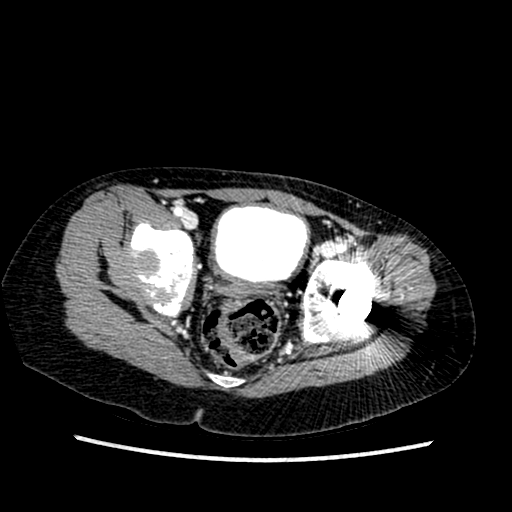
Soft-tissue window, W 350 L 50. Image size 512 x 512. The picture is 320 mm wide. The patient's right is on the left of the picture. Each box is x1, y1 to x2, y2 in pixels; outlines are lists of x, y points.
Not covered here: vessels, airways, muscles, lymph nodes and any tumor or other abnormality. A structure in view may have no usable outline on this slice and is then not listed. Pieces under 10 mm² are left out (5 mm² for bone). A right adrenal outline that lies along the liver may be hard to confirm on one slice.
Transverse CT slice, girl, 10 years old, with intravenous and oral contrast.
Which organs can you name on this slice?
Rectum and urinary bladder.
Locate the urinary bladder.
Outline [242, 203, 279, 206, 300, 214, 306, 220, 309, 227, 307, 253, 297, 274, 286, 283, 276, 286, 239, 283, 227, 279, 213, 266, 210, 242, 216, 220, 226, 208].
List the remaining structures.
- Rectum: outline [254, 296, 266, 298, 278, 310, 281, 317, 279, 334, 273, 348, 262, 357, 239, 369, 231, 369, 218, 361, 202, 344, 202, 318, 206, 308, 214, 300]
- Bones: outline [141, 223, 147, 223, 155, 230, 177, 230, 183, 233, 191, 244, 193, 250, 192, 272, 185, 293, 179, 302, 180, 308, 175, 315, 159, 312, 154, 308, 154, 304, 158, 303, 164, 306, 170, 302, 178, 294, 174, 291, 176, 285, 173, 282, 170, 286, 171, 291, 168, 292, 162, 287, 156, 287, 154, 284, 142, 281, 138, 276, 142, 275, 147, 279, 155, 275, 160, 268, 160, 260, 152, 249, 137, 250, 131, 246, 133, 233]; x1=209 y1=374 x2=243 y2=387; outline [326, 260, 365, 265, 372, 282, 371, 308, 357, 327, 351, 328, 346, 325, 341, 329, 336, 325, 340, 318, 333, 318, 326, 326, 327, 341, 311, 342, 303, 335, 303, 325, 307, 316, 304, 307, 305, 293, 312, 274]
- Skin surface: outline [140, 166, 205, 166, 296, 176, 353, 194, 405, 220, 439, 249, 467, 289, 475, 320, 474, 348, 467, 366, 447, 388, 418, 403, 341, 429, 287, 439, 237, 438, 196, 427, 153, 423, 88, 399, 34, 371, 24, 361, 14, 338, 1, 297, 1, 275, 27, 231, 58, 197, 100, 174]